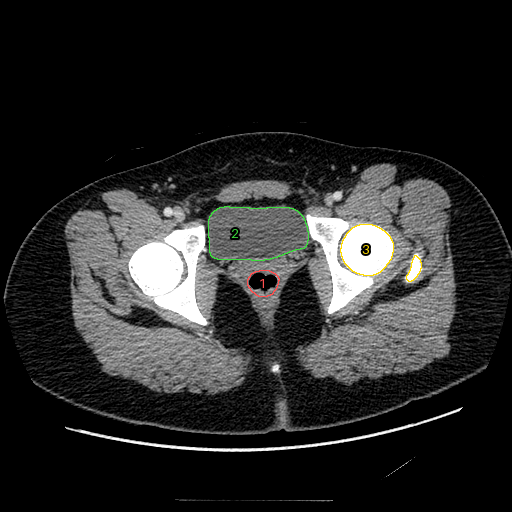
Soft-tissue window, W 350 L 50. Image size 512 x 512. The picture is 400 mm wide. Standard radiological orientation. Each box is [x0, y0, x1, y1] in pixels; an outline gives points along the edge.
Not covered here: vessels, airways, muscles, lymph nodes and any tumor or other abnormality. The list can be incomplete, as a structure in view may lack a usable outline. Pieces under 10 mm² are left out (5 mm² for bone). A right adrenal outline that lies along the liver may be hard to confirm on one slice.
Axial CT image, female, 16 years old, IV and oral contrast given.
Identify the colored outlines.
1: rectum
2: urinary bladder
3: left femoral head
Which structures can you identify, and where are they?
Right femoral head: [129, 242, 182, 295]
Urinary bladder: outline 224,206 293,208 305,220 307,244 304,248 264,260 214,258 209,252 208,219 214,210
Rectum: [247, 270, 279, 296]
Left femoral head: [340, 224, 393, 275]; [406, 255, 421, 281]
Other bones: outline 199,225 203,227 204,231 204,248 197,256 194,293 198,309 206,321 204,325 191,321 170,309 159,306 154,301 156,296 166,294 175,287 177,288 188,276 188,266 183,253 168,245 164,238 174,230 188,229; [272, 366, 277, 371]; outline 308,215 339,218 347,222 348,227 337,241 337,262 344,269 349,269 359,275 369,276 372,279 369,287 362,290 345,305 331,313 328,312 328,307 333,291 332,276 323,246 310,234 306,218
Skin surface: outline 269,130 297,132 349,146 423,154 458,170 478,188 511,245 509,296 485,366 474,376 440,393 367,421 323,431 276,431 251,437 193,435 143,424 133,425 87,411 41,389 30,375 18,349 4,302 4,290 16,254 39,219 68,195 111,174 161,160 220,136